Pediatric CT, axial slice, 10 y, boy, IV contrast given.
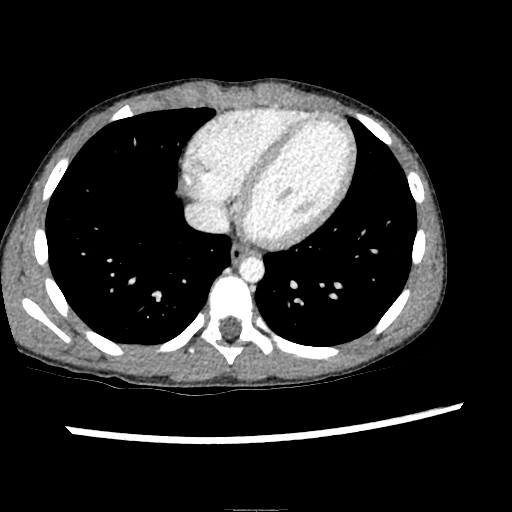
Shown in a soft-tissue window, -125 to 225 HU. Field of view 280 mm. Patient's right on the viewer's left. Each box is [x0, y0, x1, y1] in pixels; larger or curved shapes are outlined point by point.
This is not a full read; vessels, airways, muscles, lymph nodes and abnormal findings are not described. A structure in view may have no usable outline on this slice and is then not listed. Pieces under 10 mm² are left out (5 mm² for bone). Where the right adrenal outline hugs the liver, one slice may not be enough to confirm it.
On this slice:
Right lung: outline 181,108 210,108 214,113 183,144 177,158 177,184 173,194 181,203 183,219 188,226 198,232 222,234 229,239 229,264 211,282 207,298 191,322 174,337 160,343 115,341 95,331 72,308 56,282 48,259 46,213 50,199 74,157 98,131 117,120 with a hole 155,289 162,291 160,302 151,297. Heart at outline 250,108 320,111 335,115 346,122 355,145 353,174 338,205 311,233 276,251 263,249 231,232 206,232 192,227 186,220 178,190 180,157 194,134 220,114. The spinal canal is at [219, 316, 241, 338]. The esophagus is at [232, 243, 249, 266]. Left lung at outline 350,119 360,122 380,140 403,171 415,204 411,264 399,294 368,331 334,345 305,345 279,335 266,322 256,303 256,288 266,273 264,257 271,252 288,252 293,246 298,246 325,223 346,197 358,154 with a hole 333,281 340,281 344,288 336,290. Bones at outline 25,298 35,303 46,317 70,339 69,341 64,341 43,322 31,316 22,305 22,300; [33, 230, 47, 264]; outline 61,160 66,160 67,162 65,170 50,195 44,199 43,191 45,184 52,170; outline 46,279 50,279 53,281 62,293 67,305 65,315 61,314 56,309 50,299 45,286; outline 90,331 114,343 122,352 119,355 112,355 102,351 88,339 86,333; [112, 105, 132, 119]; outline 199,314 203,315 203,324 182,346 170,351 162,351 160,349 165,343 179,335 192,323; outline 229,277 241,280 248,289 252,306 251,324 254,329 268,339 272,347 271,351 266,354 252,340 241,339 241,320 233,315 227,315 218,320 218,329 221,337 215,342 219,346 228,348 240,347 242,349 230,364 202,336 210,320 211,293 221,278; [256, 318, 266, 329]; outline 274,336 303,346 333,348 337,352 332,356 328,356 326,358 307,358 298,356 283,351 278,346 277,342 274,339; outline 358,114 373,120 383,128 390,137 390,143 386,143 375,135 359,119 357,115; outline 406,290 409,292 409,294 401,311 385,329 380,332 376,332 376,328 384,314 398,297; [408, 172, 424, 202]; [412, 230, 425, 263]. The skin surface is at outline 188,78 227,81 281,78 313,84 361,102 398,129 419,156 429,176 445,236 447,271 443,298 434,318 420,335 395,353 349,375 296,387 261,389 143,388 52,367 21,350 1,301 0,240 1,231 38,166 65,130 95,105 130,90.